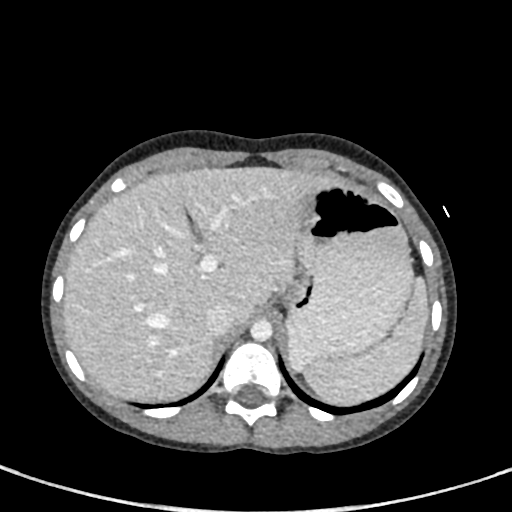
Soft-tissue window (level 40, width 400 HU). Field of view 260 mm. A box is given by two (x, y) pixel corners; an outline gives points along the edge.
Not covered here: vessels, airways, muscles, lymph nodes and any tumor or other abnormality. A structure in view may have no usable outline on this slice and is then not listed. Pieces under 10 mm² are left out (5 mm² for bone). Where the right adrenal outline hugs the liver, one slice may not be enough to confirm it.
CT, axial slice, 6-year-old girl, contrast given.
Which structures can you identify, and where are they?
- Vertebral canal: outline (245, 385) (253, 385) (257, 387) (266, 397) (258, 406) (252, 409) (249, 409) (241, 405) (234, 397) (235, 393)
- Left lung: outline (299, 391) (309, 399) (326, 407) (349, 410) (345, 412) (333, 412) (330, 410) (326, 410) (307, 401) (299, 393); outline (398, 387) (400, 387) (396, 393) (383, 402) (364, 408) (359, 408) (365, 404) (385, 396)
- Liver: outline (242, 167) (317, 172) (343, 182) (319, 187) (307, 196) (301, 209) (298, 259) (289, 280) (246, 322) (213, 339) (214, 363) (196, 390) (184, 397) (161, 402) (128, 400) (102, 391) (80, 367) (64, 327) (65, 276) (85, 228) (110, 199) (151, 176)
- Spleen: outline (419, 276) (425, 285) (427, 314) (419, 355) (410, 370) (387, 390) (356, 404) (336, 405) (320, 397) (306, 382) (304, 370) (315, 362) (359, 356) (384, 342) (402, 321) (414, 294) (414, 282)
- Stomach: outline (332, 185) (346, 185) (367, 192) (395, 211) (407, 237) (413, 286) (397, 323) (374, 347) (357, 355) (314, 361) (296, 371) (287, 356) (285, 321) (290, 296) (301, 278) (302, 215) (307, 198) (315, 191)
- Bone: (53, 276)-(63, 301); (66, 351)-(84, 380); (70, 219)-(84, 241); (112, 179)-(125, 191); (145, 407)-(179, 418); outline (245, 344) (261, 346) (271, 354) (280, 377) (278, 392) (275, 395) (270, 394) (265, 386) (251, 380) (234, 386) (230, 391) (226, 389) (223, 376) (226, 365) (233, 353); outline (230, 401) (233, 401) (246, 409) (255, 409) (264, 404) (272, 403) (276, 412) (272, 416) (261, 415) (251, 424) (249, 424) (238, 413) (228, 413) (226, 411) (225, 407); (309, 407)-(332, 421); (378, 183)-(403, 207); (393, 378)-(417, 403); (420, 241)-(432, 265); (432, 301)-(441, 329)
- Body surface (skin): outline (182, 130) (211, 130) (254, 138) (295, 133) (343, 138) (387, 163) (428, 212) (443, 239) (453, 269) (455, 333) (449, 358) (437, 385) (417, 411) (398, 427) (364, 445) (337, 453) (272, 454) (235, 450) (186, 454) (154, 447) (106, 425) (90, 413) (67, 387) (50, 355) (42, 323) (42, 279) (56, 231) (78, 197) (114, 159) (148, 139)